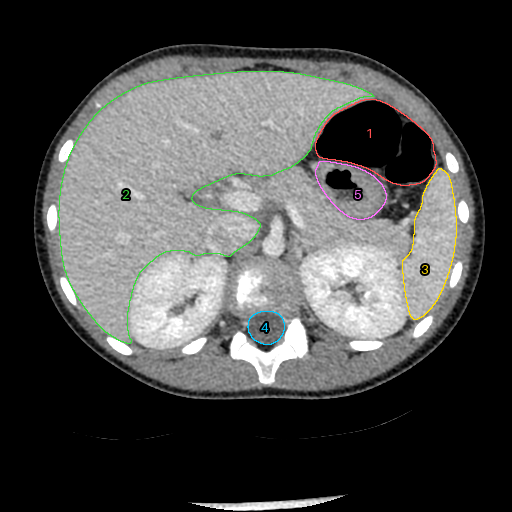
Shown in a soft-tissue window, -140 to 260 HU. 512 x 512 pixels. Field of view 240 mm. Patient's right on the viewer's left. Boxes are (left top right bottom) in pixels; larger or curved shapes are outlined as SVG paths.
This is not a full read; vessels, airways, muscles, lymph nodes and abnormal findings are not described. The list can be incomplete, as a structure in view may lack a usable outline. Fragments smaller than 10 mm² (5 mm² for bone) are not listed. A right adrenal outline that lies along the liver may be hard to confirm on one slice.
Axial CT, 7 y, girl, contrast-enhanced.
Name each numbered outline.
1: large bowel
2: liver
3: spleen
4: vertebral canal
5: stomach
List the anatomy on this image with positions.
[{"structure": "liver", "location": ["outline M237 71L300 73L350 84L374 96L360 97L333 110L319 126L310 150L291 167L263 176L236 173L197 190L191 198L196 204L245 213L260 223L257 233L230 256L219 253L194 255L183 250L166 251L157 256L139 273L133 286L127 312L131 342L120 341L105 332L87 312L64 270L58 210L68 156L93 116L122 93L157 80Z"]},
{"structure": "right kidney", "location": ["outline M174 252L188 254L194 260L206 255L225 258L228 263L225 291L218 313L197 336L172 349H150L132 336V302L143 273L159 258Z"]},
{"structure": "vertebral canal", "location": ["(247 311 284 344)"]},
{"structure": "pancreas", "location": ["outline M296 166L304 169L325 198L346 218L353 221L388 218L402 226L409 233L411 242L399 263L382 249L363 241L343 238L315 246L303 231L304 221L298 211L289 202L275 199L266 188L270 178Z"]},
{"structure": "left kidney", "location": ["outline M337 241L360 242L394 260L400 273L407 313L406 322L399 331L381 338L349 337L334 331L314 314L302 286L300 264L311 252Z"]},
{"structure": "stomach", "location": ["outline M319 161L355 166L373 175L382 184L386 193V199L382 207L371 217L364 219H356L344 214L330 201L317 181L315 169Z"]},
{"structure": "large bowel", "location": ["outline M364 99L389 104L429 135L436 164L424 181L400 185L360 165L317 155L315 142L326 121L339 110Z"]},
{"structure": "spleen", "location": ["outline M438 168L448 174L452 187L456 216L454 252L437 300L423 316L413 319L405 297L402 260L412 248L414 219L421 205L423 192Z"]},
{"structure": "bone", "location": ["(46 205 57 230)", "(58 140 73 162)", "(60 277 76 304)", "(107 337 132 355)", "(182 337 205 354)", "outline M295 318L299 320L305 332L307 350L301 357L282 361L275 371L274 380L272 382L262 383L256 369L251 363L231 356L230 346L233 337L238 332L242 333L246 341L251 345L267 353L284 341L288 325Z", "(236 270 266 306)", "(350 340 382 350)", "(413 316 432 337)", "(446 153 458 172)", "(449 262 462 287)", "(457 201 469 222)"]},
{"structure": "body surface (skin)", "location": ["outline M197 43L333 48L367 56L414 85L438 110L461 142L473 166L483 204L481 267L471 297L454 327L435 349L409 369L375 387L341 397H185L152 387L108 362L71 329L58 311L44 282L34 239L36 188L52 140L83 98L112 71L158 48Z"]}]